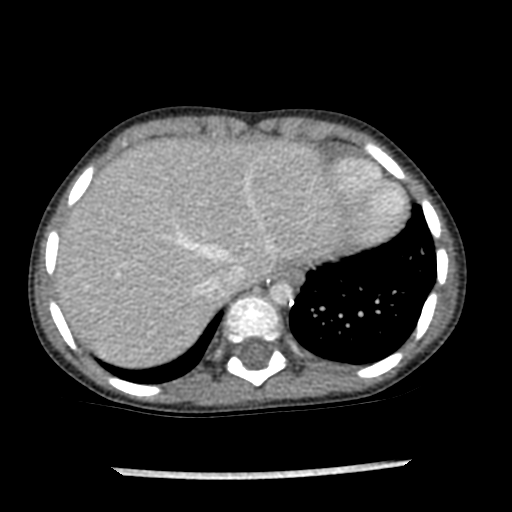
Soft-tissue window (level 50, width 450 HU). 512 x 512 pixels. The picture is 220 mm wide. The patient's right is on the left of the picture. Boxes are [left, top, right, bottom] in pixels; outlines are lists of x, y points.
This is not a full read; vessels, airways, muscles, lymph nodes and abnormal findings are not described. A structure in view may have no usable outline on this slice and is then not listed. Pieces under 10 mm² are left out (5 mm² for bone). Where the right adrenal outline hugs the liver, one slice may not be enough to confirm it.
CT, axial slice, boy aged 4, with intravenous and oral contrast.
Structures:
Liver: outline 184,137 286,140 318,148 324,159 319,178 319,246 298,263 277,260 261,277 226,296 194,338 176,354 145,366 121,365 92,351 80,340 66,318 57,286 62,237 77,204 110,162 143,142
Right lung: outline 217,316 219,317 219,320 201,358 190,370 178,377 157,383 137,382 125,379 107,367 107,365 115,368 137,371 156,368 168,364 188,351
Spinal canal: [241, 337, 272, 368]
Esophagus: [274, 265, 303, 285]
Left lung: outline 415,206 421,210 433,244 435,279 415,325 404,341 387,355 361,363 330,359 305,347 292,332 290,312 308,274 328,265 342,265 390,242 406,227 with a hole 319,305 324,305 326,310 314,318 309,309
Heart: outline 347,157 374,161 386,181 403,187 407,199 405,215 391,234 375,243 351,248 341,246 347,224 347,209 328,173 337,161
Bones: [45, 231, 58, 273]; [50, 302, 75, 348]; [68, 167, 92, 205]; [109, 378, 159, 396]; [228, 297, 277, 342]; outline 275,351 278,351 283,356 285,360 284,366 267,377 259,385 255,385 250,381 228,370 228,362 232,357 237,358 247,370 265,369 268,366 270,359; [358, 353, 401, 377]; outline 368,144 371,144 379,148 385,153 396,163 404,176 402,178 399,178 384,167 366,149 366,146; [416, 294, 436, 338]; [422, 200, 440, 237]; [437, 249, 448, 283]
Skin surface: outline 172,106 328,110 361,120 391,140 431,183 449,211 461,239 466,265 465,294 457,322 444,342 411,373 373,395 337,403 222,416 180,417 143,411 95,393 64,371 43,347 30,313 29,263 41,218 68,173 103,135 135,115